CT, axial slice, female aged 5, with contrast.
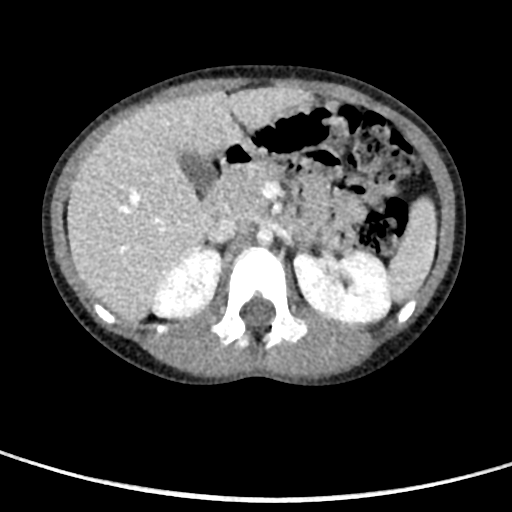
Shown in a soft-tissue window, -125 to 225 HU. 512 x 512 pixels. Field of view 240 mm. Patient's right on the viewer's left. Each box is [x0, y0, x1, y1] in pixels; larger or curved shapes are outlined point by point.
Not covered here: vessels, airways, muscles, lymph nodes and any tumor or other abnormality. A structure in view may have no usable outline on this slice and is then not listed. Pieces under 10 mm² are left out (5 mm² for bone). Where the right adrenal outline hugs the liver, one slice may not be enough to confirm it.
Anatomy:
Spinal canal: outline 258,299 269,300 273,304 275,310 274,318 269,323 261,326 252,325 244,320 240,314 243,305 247,302. The liver is at outline 267,87 300,88 314,99 252,125 212,153 187,147 179,147 175,151 173,162 201,207 204,237 199,245 183,251 164,266 153,286 148,310 142,317 127,319 114,312 83,282 70,246 70,191 89,154 119,122 152,104 207,92 234,94; about 54.9 cm² on this slice. The gallbladder is at outline 181,149 201,154 207,157 212,163 217,173 217,176 213,186 208,191 201,191 196,189 187,181 183,175 176,161 177,153; about 2.6 cm² on this slice. Spleen at outline 423,197 431,200 435,214 433,260 429,273 420,288 408,300 396,305 391,298 390,261 397,253 406,234 414,204; about 7.1 cm² on this slice. The stomach is at outline 312,106 330,106 334,109 339,123 339,131 334,140 299,153 268,158 259,157 245,141 245,133 253,128 284,114; about 7.6 cm² on this slice. Pancreas: outline 265,162 276,164 281,172 280,176 264,179 260,184 260,191 267,205 267,214 254,221 238,220 227,212 222,202 221,189 224,179 230,171 236,168; about 5.3 cm² on this slice. Duodenum at outline 237,141 243,142 257,159 252,163 233,167 223,175 218,189 218,198 226,216 219,222 213,223 209,220 205,213 203,200 205,196 215,187 221,175 222,167 219,157 221,151 229,144; about 3.0 cm² on this slice. Small intestine: outline 325,146 351,172 374,184 395,189 364,210 343,248 304,237 291,230 283,218 288,190 280,161; about 15.0 cm² on this slice. The large intestine is at outline 337,102 368,108 386,116 416,150 422,163 420,173 403,183 385,184 351,169 333,145 342,130; outline 391,194 400,194 408,201 405,230 394,253 390,256 381,256 364,249 352,247 352,241 364,215 377,202; about 16.1 cm² on this slice. Right kidney at outline 203,248 214,248 221,256 221,270 217,286 208,305 200,312 188,317 163,318 156,315 152,310 152,299 163,273 184,255; about 7.9 cm² on this slice. Left kidney: outline 353,251 377,257 386,272 389,304 385,315 374,322 342,321 315,312 306,302 296,278 294,258 299,254 308,254 327,273 348,285 350,278 344,269 343,259 347,253; about 11.2 cm² on this slice. Skeleton at [95, 305, 114, 322]; outline 251,248 264,248 281,264 288,311 293,319 299,320 298,324 303,323 306,329 295,341 282,338 267,347 276,309 273,302 260,293 252,295 245,301 238,312 244,323 244,331 240,338 246,343 241,345 240,339 236,338 225,344 223,341 227,336 221,337 213,330 226,312 230,278 236,261 244,251; [399, 301, 414, 321]. Outer skin contour at outline 229,64 310,66 371,84 417,114 442,141 456,166 465,202 465,239 456,279 441,308 420,336 395,360 366,377 328,387 303,387 259,379 222,385 190,385 163,379 125,361 96,340 71,313 52,279 44,252 42,204 51,172 67,146 95,117 126,96 183,72.